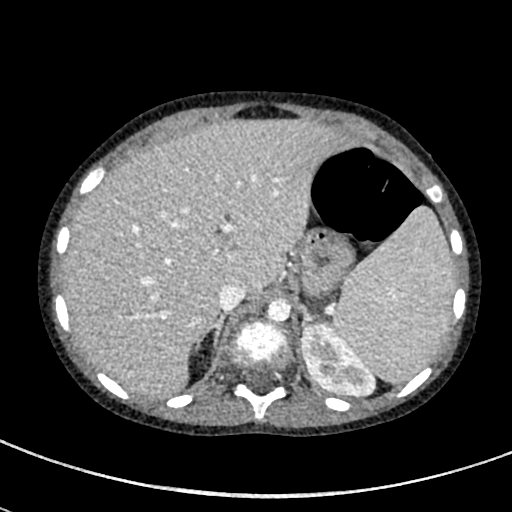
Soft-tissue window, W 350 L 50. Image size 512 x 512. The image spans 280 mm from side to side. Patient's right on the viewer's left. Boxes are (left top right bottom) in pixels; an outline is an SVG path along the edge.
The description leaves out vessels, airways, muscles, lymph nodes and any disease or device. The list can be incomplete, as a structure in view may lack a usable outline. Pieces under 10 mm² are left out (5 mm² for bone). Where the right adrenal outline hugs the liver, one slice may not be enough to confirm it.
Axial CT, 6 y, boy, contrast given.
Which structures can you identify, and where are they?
[{"structure": "liver", "location": ["outline M274 120L320 124L359 142L329 151L314 166L308 181L304 230L288 253L285 267L260 293L244 298L233 309H220L215 320L201 331L187 354L189 379L185 388L172 396L151 397L124 387L104 371L72 327L66 296L65 262L76 221L106 176L134 156L206 126Z"]},
{"structure": "right adrenal", "location": ["outline M222 312L225 313V318L219 332L217 347L215 349L213 347L215 331L212 329L201 342L198 350H196V343L202 333L216 322Z"]},
{"structure": "vertebral canal", "location": ["outline M259 364H264L270 368L274 376L272 384L267 389L264 390H258L254 388L248 381V374L250 370L254 366Z"]},
{"structure": "left adrenal", "location": ["(298 302 316 326)"]},
{"structure": "stomach", "location": ["outline M312 228H324L336 233L347 241L356 252L353 269L330 293L318 299L308 297L301 287L302 246L304 236Z"]},
{"structure": "left kidney", "location": ["outline M313 323L324 324L332 328L373 375L375 387L369 395L350 396L332 392L320 385L310 375L304 360L301 340L304 330Z"]},
{"structure": "large bowel", "location": ["outline M355 145H366L393 163L424 197L423 202L414 207L380 243L366 244L338 233L321 222L312 206L309 185L315 167L329 153Z"]},
{"structure": "spleen", "location": ["outline M420 206L432 211L449 248L453 269L450 316L444 335L428 362L411 378L389 382L359 357L334 327L332 320L343 282Z"]},
{"structure": "bone", "location": ["(56 297 67 327)", "(58 228 68 251)", "(81 170 103 192)", "(99 374 126 397)", "(168 396 190 407)", "outline M240 385H243L257 396H265L277 388H281L284 393L281 397L273 400L267 406L262 416L258 417L252 404L245 397L238 395L236 393V390Z", "outline M257 323L271 327L282 336V340L276 349L266 357L259 359L254 358L248 349L240 346L238 343V339L243 330L245 328H251Z", "(326 398 348 410)", "(400 369 429 395)", "(428 187 441 201)", "(451 232 461 252)", "(454 290 464 316)"]},
{"structure": "body surface (skin)", "location": ["outline M226 90L308 92L370 106L401 125L430 154L455 188L471 221L479 250L481 294L478 316L469 346L456 370L429 400L413 411L375 427L335 435H179L127 421L108 411L80 388L56 354L40 313L37 266L44 226L62 187L95 148L139 114L173 99Z"]}]